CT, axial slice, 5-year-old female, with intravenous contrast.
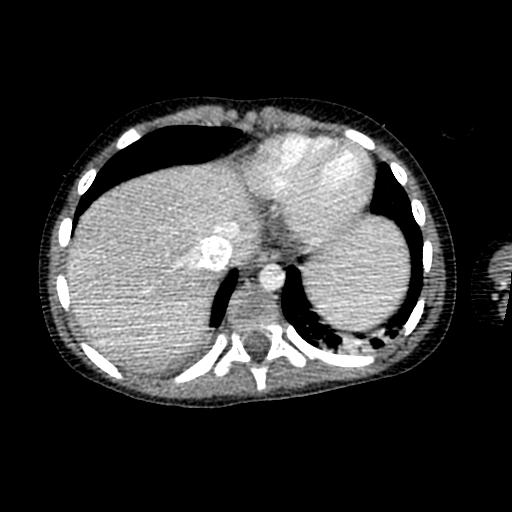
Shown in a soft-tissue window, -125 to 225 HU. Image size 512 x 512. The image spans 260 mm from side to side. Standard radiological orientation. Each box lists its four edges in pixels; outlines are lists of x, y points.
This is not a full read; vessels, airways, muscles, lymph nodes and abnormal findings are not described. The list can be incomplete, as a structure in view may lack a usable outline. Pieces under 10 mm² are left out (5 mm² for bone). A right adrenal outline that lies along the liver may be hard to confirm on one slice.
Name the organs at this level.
Liver, right lung, spinal canal, heart, esophagus, left lung and spleen.
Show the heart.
Outline (290, 132) (349, 140) (365, 152) (372, 167) (371, 190) (364, 206) (313, 243) (303, 243) (291, 233) (281, 205) (259, 193) (250, 174) (250, 163) (259, 146); about 25.2 cm² on this slice.
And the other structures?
Liver: outline (202, 162) (223, 164) (234, 172) (257, 206) (262, 231) (245, 260) (227, 269) (219, 278) (209, 305) (201, 346) (186, 360) (166, 370) (138, 372) (127, 369) (96, 348) (74, 312) (68, 286) (68, 261) (76, 226) (85, 211) (114, 187) (156, 170); about 74.6 cm² on this slice
Right lung: outline (172, 126) (233, 128) (238, 130) (240, 135) (207, 159) (169, 163) (125, 177) (103, 190) (82, 211) (78, 210) (82, 197) (113, 157) (145, 136); outline (232, 274) (235, 274) (235, 283) (227, 298) (227, 303) (225, 305) (223, 314) (218, 320) (213, 315) (214, 302) (222, 285); about 13.1 cm² on this slice
Spinal canal: left=244, top=332, right=268, bottom=358
Esophagus: left=253, top=247, right=278, bottom=265
Left lung: outline (291, 267) (298, 272) (299, 283) (307, 303) (307, 309) (315, 315) (317, 318) (317, 323) (322, 326) (323, 331) (317, 336) (311, 332) (307, 336) (300, 334) (284, 313) (282, 307) (282, 294) (286, 285) (287, 272); outline (383, 164) (388, 167) (404, 191) (409, 202) (411, 215) (421, 235) (421, 285) (415, 302) (408, 310) (405, 320) (397, 316) (410, 294) (413, 275) (410, 245) (404, 231) (394, 218) (372, 208) (372, 201) (376, 191) (376, 180) (380, 167); about 10.3 cm² on this slice
Spleen: outline (364, 213) (382, 214) (397, 224) (407, 243) (411, 271) (407, 295) (393, 315) (378, 328) (356, 336) (340, 333) (320, 320) (306, 295) (301, 271) (316, 250); about 25.6 cm² on this slice
Skeleton: left=56, top=276, right=69, bottom=307; left=58, top=218, right=71, bottom=245; left=78, top=170, right=95, bottom=193; outline (82, 344) (89, 346) (103, 356) (116, 369) (120, 377) (118, 378) (110, 375) (95, 364) (86, 354); left=118, top=129, right=139, bottom=147; outline (220, 335) (222, 335) (225, 338) (226, 342) (210, 368) (203, 374) (192, 379) (178, 381) (177, 378) (179, 376) (198, 362) (212, 348) (218, 336); outline (233, 335) (238, 336) (238, 339) (241, 342) (242, 347) (249, 356) (249, 359) (246, 362) (233, 359) (229, 363) (230, 364) (227, 368) (227, 371) (222, 375) (217, 375) (215, 368) (232, 348); left=252, top=368, right=265, bottom=389; outline (272, 325) (279, 326) (281, 328) (281, 338) (305, 359) (305, 363) (302, 366) (295, 365) (286, 355) (283, 354) (271, 359) (267, 358) (272, 342) (272, 332) (268, 327); outline (289, 326) (291, 326) (304, 341) (319, 350) (329, 351) (333, 354) (341, 354) (345, 356) (370, 356) (372, 360) (363, 366) (344, 367) (328, 363) (317, 356) (310, 358) (288, 337) (286, 330); left=346, top=130, right=373, bottom=149; left=391, top=163, right=407, bottom=184; left=405, top=300, right=423, bottom=334; left=412, top=200, right=425, bottom=224; left=423, top=241, right=432, bottom=271
Outer skin contour: outline (188, 96) (225, 99) (293, 96) (334, 102) (372, 118) (411, 153) (441, 205) (459, 267) (453, 316) (440, 343) (428, 356) (402, 373) (375, 381) (303, 397) (207, 409) (160, 405) (129, 397) (87, 379) (64, 360) (46, 326) (38, 287) (40, 242) (56, 193) (86, 147) (115, 120) (147, 104); left=470, top=236, right=510, bottom=327